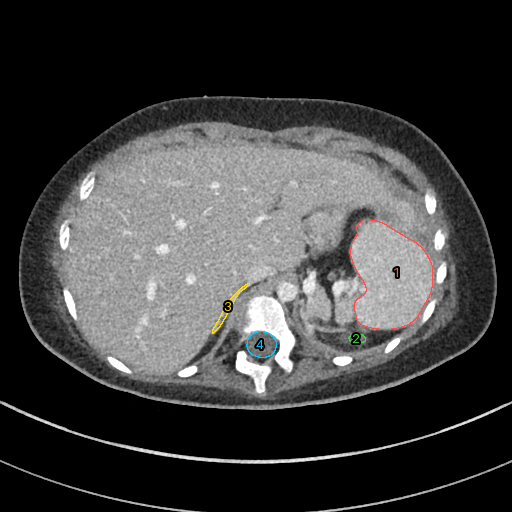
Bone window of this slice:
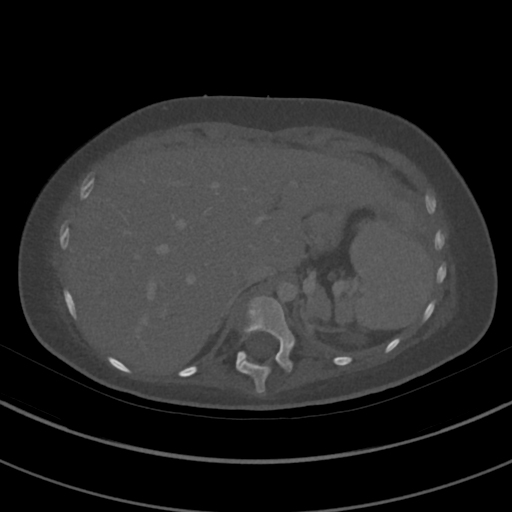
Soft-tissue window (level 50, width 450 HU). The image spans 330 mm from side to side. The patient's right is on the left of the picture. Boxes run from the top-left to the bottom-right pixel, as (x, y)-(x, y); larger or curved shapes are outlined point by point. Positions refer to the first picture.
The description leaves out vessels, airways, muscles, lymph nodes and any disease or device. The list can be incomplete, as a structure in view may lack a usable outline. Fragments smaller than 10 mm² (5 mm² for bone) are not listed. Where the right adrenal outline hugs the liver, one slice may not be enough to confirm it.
Pediatric CT, axial slice, 13 y, male, contrast given.
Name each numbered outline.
1: spleen
2: left kidney
3: right adrenal gland
4: spinal canal
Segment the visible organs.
- Spinal canal: (246, 331)-(276, 357)
- Liver: outline (238, 146) (299, 149) (353, 162) (373, 174) (396, 202) (357, 206) (321, 203) (307, 211) (301, 218) (304, 250) (299, 262) (289, 268) (269, 264) (251, 268) (216, 316) (200, 348) (178, 368) (169, 372) (153, 372) (116, 357) (88, 333) (67, 278) (70, 239) (82, 205) (107, 176) (144, 156) (174, 150)
- Spleen: outline (363, 219) (382, 222) (413, 240) (422, 247) (431, 262) (431, 292) (418, 316) (407, 325) (378, 329) (361, 325) (356, 319) (354, 302) (366, 288) (353, 265) (350, 248) (357, 233) (356, 226)
- Stomach: (307, 207)-(347, 253)
- Pancreas: (306, 284)-(331, 321); (334, 293)-(359, 324)
- Right adrenal gland: outline (247, 283) (249, 283) (249, 285) (239, 292) (222, 323) (212, 333) (212, 329) (227, 302) (242, 286)
- Left adrenal gland: outline (302, 311) (304, 312) (305, 318) (309, 323) (328, 328) (342, 327) (346, 328) (346, 330) (323, 331) (314, 329) (314, 334) (310, 334) (303, 322) (301, 316)
- Left kidney: (348, 333)-(365, 343)
- Bones: (60, 226)-(69, 248); (64, 291)-(75, 316); (80, 180)-(93, 198); (108, 357)-(128, 371); (179, 366)-(196, 376); outline (240, 352) (243, 352) (245, 354) (246, 359) (249, 362) (261, 366) (267, 366) (269, 368) (269, 372) (265, 378) (263, 383) (263, 390) (261, 392) (257, 391) (255, 381) (249, 374) (243, 373) (237, 369) (236, 359); outline (258, 296) (271, 298) (283, 311) (285, 322) (293, 337) (293, 345) (288, 354) (288, 359) (291, 363) (291, 368) (289, 370) (285, 369) (276, 360) (276, 355) (280, 349) (280, 342) (275, 336) (264, 330) (255, 330) (250, 332) (245, 331) (245, 328) (250, 321) (248, 316) (249, 304); (334, 356)-(350, 365); (386, 338)-(399, 351); (423, 301)-(434, 319); (426, 196)-(435, 213); (434, 232)-(443, 249); (436, 265)-(445, 282)
- Skin surface: outline (194, 96) (320, 98) (351, 102) (398, 116) (425, 133) (461, 176) (487, 229) (495, 261) (497, 288) (493, 314) (483, 334) (464, 352) (395, 387) (332, 403) (269, 410) (192, 407) (144, 399) (101, 385) (52, 353) (39, 341) (26, 319) (18, 284) (20, 244) (34, 203) (59, 168) (105, 129) (147, 106)